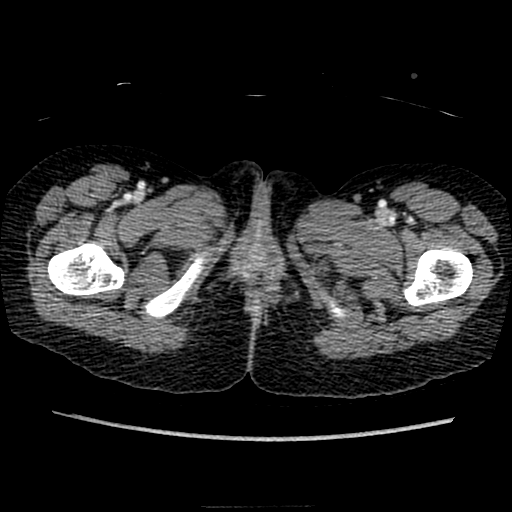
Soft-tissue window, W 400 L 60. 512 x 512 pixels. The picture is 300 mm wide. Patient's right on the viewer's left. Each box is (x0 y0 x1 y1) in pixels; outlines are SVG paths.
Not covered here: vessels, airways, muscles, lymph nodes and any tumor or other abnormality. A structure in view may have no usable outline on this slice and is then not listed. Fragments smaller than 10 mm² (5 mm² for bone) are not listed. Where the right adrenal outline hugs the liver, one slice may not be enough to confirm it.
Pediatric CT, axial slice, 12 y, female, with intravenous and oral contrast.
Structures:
The right proximal femur is at outline M86 243L97 245L111 262L121 269L123 280L118 288L76 295L65 293L54 285L48 273V264L51 259Z. The left proximal femur is at outline M430 250L462 254L471 265L470 282L465 291L457 296L428 303H410L406 295L414 282L419 260L425 252Z. Other bones: outline M198 258L201 259L199 265L200 270L190 284V286L183 293L178 305L170 312L162 316H154L150 314L145 307L150 301L168 290L176 283Z. The outer skin contour is at outline M84 144H121L142 148L200 174L243 160L267 170L295 172L324 191L334 190L371 168L402 162L449 164L480 176L501 195L510 211V299L489 356L470 371L444 377L410 393L330 399L278 395L249 381L211 393H164L138 389L97 377L60 355L24 340L12 328L1 299V211L14 185L33 166L55 152Z.